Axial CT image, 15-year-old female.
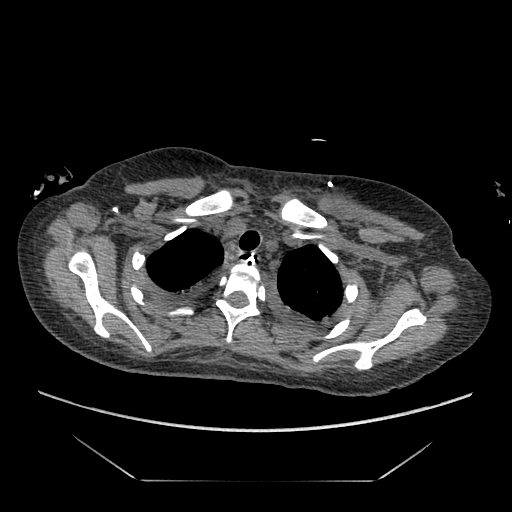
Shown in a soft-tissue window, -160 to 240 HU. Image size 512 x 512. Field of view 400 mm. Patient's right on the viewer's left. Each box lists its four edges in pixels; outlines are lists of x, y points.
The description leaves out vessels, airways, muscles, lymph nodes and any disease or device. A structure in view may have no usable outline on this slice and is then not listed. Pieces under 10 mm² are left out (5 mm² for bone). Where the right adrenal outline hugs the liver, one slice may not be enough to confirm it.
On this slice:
- Spinal canal: outline (234, 291) (241, 291) (245, 294) (247, 302) (242, 307) (235, 307) (230, 304) (228, 298) (229, 295)
- Right lung: outline (191, 228) (214, 236) (223, 248) (223, 259) (204, 278) (189, 287) (169, 291) (159, 286) (150, 277) (146, 269) (146, 261) (156, 250)
- Left lung: outline (307, 242) (315, 244) (335, 265) (344, 288) (340, 306) (331, 317) (320, 322) (292, 312) (282, 303) (276, 288) (276, 269) (282, 250)
- Esophagus: outline (245, 251) (258, 252) (260, 256) (259, 262) (254, 265) (238, 262) (236, 258) (237, 255)
- Bones: outline (79, 252) (86, 253) (93, 263) (97, 275) (97, 287) (101, 297) (122, 313) (138, 330) (148, 343) (150, 347) (149, 350) (145, 347) (133, 328) (114, 313) (106, 312) (101, 317) (101, 323) (108, 334) (106, 337) (99, 334) (95, 330) (94, 327) (96, 317) (94, 310) (86, 297) (84, 282) (69, 267) (70, 261); left=132, top=253, right=143, bottom=269; left=132, top=288, right=142, bottom=303; left=166, top=227, right=184, bottom=239; left=178, top=310, right=190, bottom=313; outline (221, 191) (226, 191) (231, 199) (231, 204) (227, 209) (220, 212) (209, 213) (204, 215) (191, 215) (187, 212) (186, 209) (192, 203); outline (239, 264) (245, 264) (256, 269) (259, 275) (256, 282) (256, 288) (262, 287) (264, 290) (264, 296) (263, 298) (257, 297) (255, 300) (255, 306) (258, 313) (240, 320) (234, 326) (231, 332) (231, 338) (228, 340) (228, 323) (216, 303) (219, 300) (223, 300) (234, 308) (242, 308) (249, 303) (246, 294) (240, 289) (234, 290) (227, 295) (224, 294) (226, 285) (221, 281) (224, 278) (227, 280) (230, 277) (232, 269); outline (291, 200) (297, 200) (322, 216) (326, 221) (325, 225) (322, 227) (309, 227) (284, 219) (282, 216) (282, 209); outline (414, 309) (419, 311) (425, 318) (424, 322) (420, 325) (407, 327) (397, 337) (376, 349) (371, 356) (371, 365) (369, 367) (361, 369) (356, 366) (356, 363) (361, 356) (361, 352) (357, 349) (352, 348) (337, 349) (316, 361) (314, 359) (314, 357) (320, 352) (336, 346) (344, 344) (354, 344) (359, 342) (368, 343) (384, 338) (395, 327) (397, 322) (405, 312); left=320, top=246, right=337, bottom=262; outline (344, 320) (348, 321) (346, 328) (338, 335) (334, 337) (328, 337) (328, 335) (334, 327); left=346, top=286, right=357, bottom=301
- Skin surface: outline (173, 147) (201, 150) (237, 166) (375, 180) (419, 198) (442, 217) (458, 252) (487, 282) (491, 305) (483, 330) (471, 345) (432, 373) (398, 389) (366, 397) (346, 397) (271, 383) (133, 373) (103, 365) (77, 353) (54, 337) (30, 306) (18, 265) (18, 238) (22, 224) (41, 196) (80, 184) (116, 162) (151, 150)